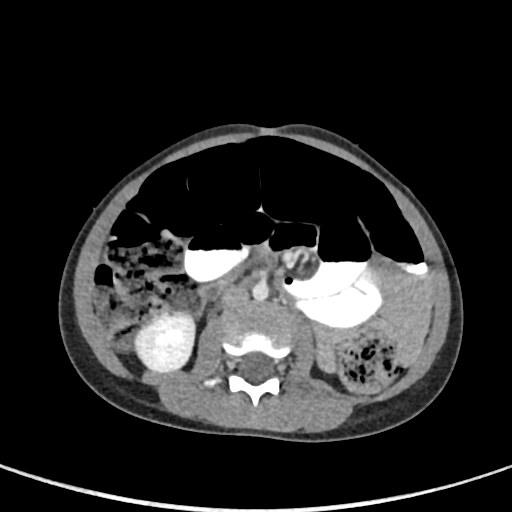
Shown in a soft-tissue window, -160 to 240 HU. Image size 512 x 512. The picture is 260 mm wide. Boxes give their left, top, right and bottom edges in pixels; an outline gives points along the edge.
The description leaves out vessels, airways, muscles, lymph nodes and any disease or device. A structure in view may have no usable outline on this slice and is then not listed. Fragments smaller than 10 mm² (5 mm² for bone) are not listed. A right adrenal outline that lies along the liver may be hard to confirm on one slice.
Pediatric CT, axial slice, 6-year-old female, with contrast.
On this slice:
Small bowel: outline (365, 168) (386, 182) (417, 233) (431, 281) (432, 312) (421, 350) (411, 364) (408, 365) (398, 354) (384, 328) (366, 325) (354, 329) (339, 343) (336, 372) (332, 374) (323, 371) (318, 364) (316, 338) (309, 319) (302, 312) (290, 308) (288, 298) (276, 288) (274, 273) (269, 268) (260, 265) (250, 267) (210, 301) (201, 285) (186, 270) (185, 249) (192, 238) (222, 224) (227, 214) (260, 212) (277, 222) (322, 225) (356, 204)
Large bowel: outline (261, 134) (284, 135) (356, 164) (361, 170) (361, 183) (355, 201) (318, 224) (282, 221) (261, 210) (229, 212) (220, 209) (222, 221) (190, 237) (183, 249) (184, 271) (204, 295) (200, 313) (178, 312) (157, 317) (135, 333) (129, 352) (119, 353) (98, 324) (91, 291) (93, 271) (118, 210) (142, 179) (161, 164) (186, 156) (188, 169) (190, 155) (197, 150); outline (367, 327) (379, 328) (388, 335) (394, 351) (405, 369) (393, 383) (382, 391) (362, 394) (352, 392) (345, 387) (340, 378) (338, 362) (344, 340) (352, 332)
Right kidney: outline (179, 314) (191, 317) (194, 323) (194, 340) (189, 357) (178, 369) (168, 372) (155, 371) (149, 368) (136, 352) (134, 345) (136, 336) (148, 324) (167, 316)
Bone: outline (252, 334) (259, 334) (266, 337) (270, 341) (271, 345) (276, 349) (286, 348) (286, 354) (281, 357) (274, 357) (261, 350) (255, 349) (239, 355) (234, 355) (226, 350) (225, 346) (227, 344) (234, 347) (239, 347) (244, 339); outline (233, 376) (241, 378) (252, 386) (260, 385) (274, 378) (277, 380) (279, 388) (276, 393) (268, 391) (264, 392) (255, 403) (247, 392) (243, 390) (233, 391) (230, 388) (230, 378)
Body surface (skin): outline (230, 124) (263, 130) (308, 125) (337, 134) (360, 148) (404, 185) (437, 226) (459, 279) (463, 307) (461, 342) (445, 385) (428, 406) (409, 420) (376, 434) (328, 442) (195, 432) (148, 421) (115, 407) (93, 391) (76, 371) (62, 340) (58, 299) (66, 260) (82, 226) (103, 197) (128, 174) (185, 138)